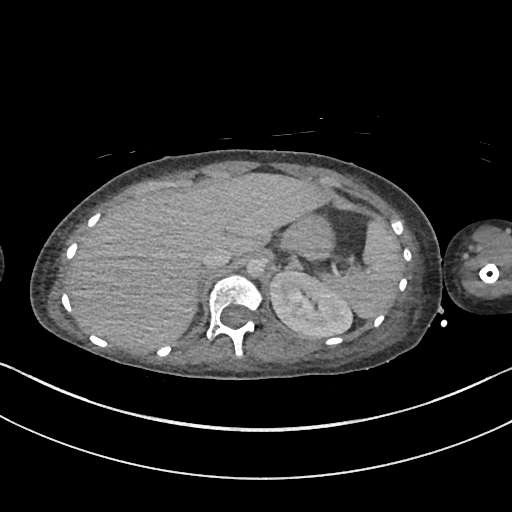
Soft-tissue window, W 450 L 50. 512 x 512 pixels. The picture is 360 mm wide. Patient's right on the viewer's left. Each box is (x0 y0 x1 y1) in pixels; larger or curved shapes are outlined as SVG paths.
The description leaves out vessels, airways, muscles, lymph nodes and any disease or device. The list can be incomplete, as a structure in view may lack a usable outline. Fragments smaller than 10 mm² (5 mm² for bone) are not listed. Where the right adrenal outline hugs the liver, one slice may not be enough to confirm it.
Pediatric CT, axial slice, 16-year-old girl, with contrast.
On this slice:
| Structure | Location |
|---|---|
| Spinal canal | (220 305 250 329) |
| Esophagus | (280 234 294 250) |
| Liver | outline M248 173H271L302 180L321 188L328 199L276 228L270 240L256 249L238 255L224 248L208 250L201 260L197 279L195 313L183 333L173 341L147 353L133 354L81 328L68 297V276L81 244L105 215L147 195L208 186Z |
| Spleen | outline M372 221L379 223L393 239L401 259V272L397 289L389 305L372 317H362L326 284L318 273L324 272L341 277L365 270L368 266L363 260V255L367 227Z |
| Stomach | (287 214 336 260) |
| Pancreas | (332 253 360 273) |
| Right adrenal gland | (199 277 206 294) |
| Left adrenal gland | (284 262 303 270) |
| Left kidney | outline M284 271L308 274L335 293L349 307L352 315L351 325L343 332L325 337L303 335L288 327L275 311L270 298L273 277Z |
| Bones | (62 294 70 310); (67 244 76 258); (88 214 99 226); (90 335 106 346); (157 346 170 356); outline M231 276L245 278L254 286L261 298L255 309H250L241 303H237L235 299L221 309L219 320L225 326L236 330L249 321L252 322L254 326L252 331L247 330L243 333L240 355L236 354L234 342L226 333H217L213 339H210L207 335L212 317L210 309L211 293L218 282Z; (326 337 341 344); (374 316 383 326); (392 221 402 233); (399 279 406 290); (404 249 410 260); (479 263 498 283) |
| Skin surface | outline M230 148L320 154L349 162L385 178L404 191L421 209L437 237L442 258L451 239L470 224L490 219L511 222V312L495 315L473 313L455 304L444 287L440 293L441 307L429 322L426 332L413 347L392 360L351 373L270 379H201L155 373L123 365L77 347L41 324L30 298L32 272L45 242L72 209L114 177L140 164L168 156Z |